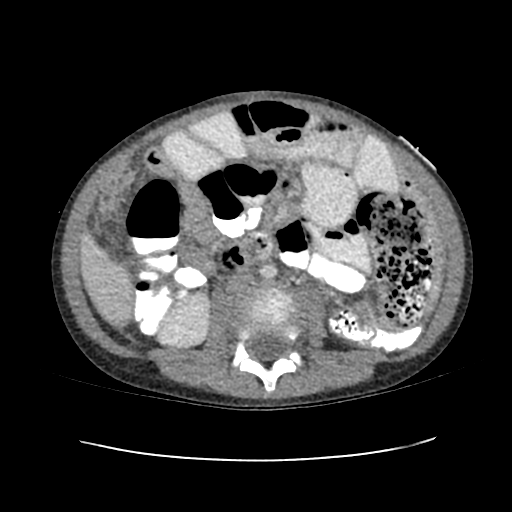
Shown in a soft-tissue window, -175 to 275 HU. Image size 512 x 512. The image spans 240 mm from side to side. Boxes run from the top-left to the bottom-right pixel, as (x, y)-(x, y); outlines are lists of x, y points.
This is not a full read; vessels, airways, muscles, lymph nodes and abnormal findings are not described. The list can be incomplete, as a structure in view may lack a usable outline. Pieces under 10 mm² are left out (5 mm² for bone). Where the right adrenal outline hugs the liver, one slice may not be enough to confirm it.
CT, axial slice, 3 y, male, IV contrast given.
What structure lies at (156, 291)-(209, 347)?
Right kidney.
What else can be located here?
- Liver: outline (84, 230) (88, 232) (94, 243) (115, 261) (129, 277) (132, 285) (132, 310) (123, 327) (115, 327) (110, 324) (98, 312) (90, 298) (82, 275) (80, 261) (80, 239)
- Small intestine: outline (263, 98) (290, 100) (353, 122) (375, 134) (393, 152) (399, 192) (368, 185) (358, 193) (352, 207) (353, 218) (365, 238) (372, 263) (372, 282) (366, 292) (359, 295) (344, 293) (281, 263) (275, 253) (274, 235) (266, 228) (249, 229) (241, 237) (218, 237) (209, 256) (217, 273) (215, 275) (209, 276) (182, 260) (179, 244) (184, 234) (184, 203) (180, 189) (171, 178) (149, 172) (144, 164) (144, 154) (152, 143) (173, 130) (229, 106)
- Large intestine: outline (152, 177) (166, 178) (176, 187) (181, 200) (181, 236) (176, 245) (177, 255) (182, 264) (199, 270) (207, 281) (177, 298) (165, 312) (154, 335) (146, 337) (133, 322) (134, 273) (124, 237) (123, 217) (135, 189); (212, 229)-(273, 275); outline (401, 166) (407, 169) (425, 194) (435, 214) (444, 248) (444, 274) (435, 311) (419, 341) (403, 351) (383, 352) (337, 341) (328, 332) (325, 319) (332, 306) (364, 298) (372, 292) (372, 255) (355, 218) (354, 206) (360, 194) (370, 187) (399, 194)
- Skeleton: outline (240, 343) (243, 345) (248, 357) (256, 361) (267, 371) (271, 370) (274, 363) (280, 358) (285, 358) (288, 360) (290, 358) (290, 354) (293, 352) (295, 352) (299, 356) (299, 363) (294, 363) (296, 367) (294, 371) (285, 372) (279, 375) (275, 381) (274, 388) (268, 391) (265, 387) (263, 380) (259, 376) (247, 371) (242, 371) (239, 368) (238, 364) (236, 366) (233, 364) (236, 349); (260, 298)-(284, 320); (289, 333)-(295, 338)
- Outer skin contour: outline (231, 94) (312, 95) (352, 108) (412, 144) (429, 160) (452, 192) (465, 220) (471, 244) (471, 290) (464, 315) (450, 341) (413, 376) (381, 393) (332, 404) (273, 410) (226, 409) (188, 403) (118, 381) (98, 368) (72, 338) (56, 301) (51, 259) (60, 216) (76, 185) (101, 156) (142, 126) (186, 106)